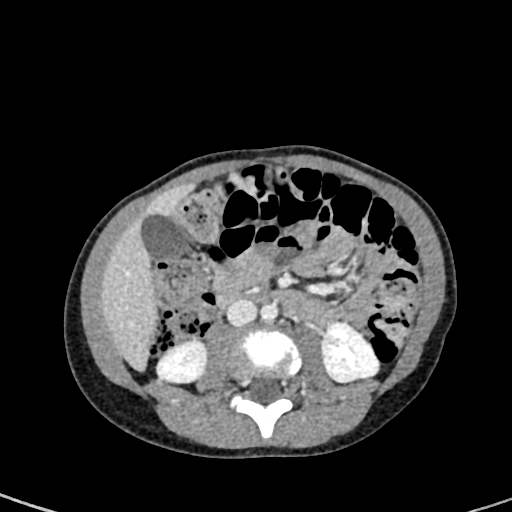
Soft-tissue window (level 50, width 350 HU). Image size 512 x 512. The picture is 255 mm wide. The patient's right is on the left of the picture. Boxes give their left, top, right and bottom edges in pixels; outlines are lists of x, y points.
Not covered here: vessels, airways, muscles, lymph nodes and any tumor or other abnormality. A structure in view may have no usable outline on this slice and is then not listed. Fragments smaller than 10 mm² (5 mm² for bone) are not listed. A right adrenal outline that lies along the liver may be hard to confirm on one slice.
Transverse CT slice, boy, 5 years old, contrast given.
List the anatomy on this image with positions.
[{"structure": "liver", "location": ["outline (137, 219) (137, 234) (149, 262) (156, 304) (147, 358) (141, 371) (127, 361) (114, 342) (106, 326) (101, 301) (102, 283) (112, 250) (123, 232)", "outline (188, 184) (195, 185) (170, 214) (160, 211) (146, 212) (148, 206) (156, 197) (169, 190)"]},
{"structure": "gallbladder", "location": ["left=140, top=213, right=184, bottom=258"]},
{"structure": "duodenum", "location": ["left=217, top=294, right=261, bottom=307"]},
{"structure": "small intestine", "location": ["outline (269, 162) (272, 163) (274, 181) (281, 186) (287, 184) (290, 192) (301, 202) (318, 198) (328, 202) (345, 181) (352, 181) (369, 188) (393, 206) (397, 222) (387, 239) (375, 240) (367, 231) (362, 231) (357, 237) (361, 252) (378, 266) (373, 306) (365, 319) (362, 333) (344, 321) (333, 321) (322, 328) (312, 321) (301, 320) (296, 315) (285, 313) (276, 299) (264, 304) (264, 291) (260, 285) (241, 293) (215, 290) (215, 272) (205, 251) (209, 245) (217, 243) (221, 235) (227, 200) (222, 180) (254, 197) (259, 191) (254, 183) (255, 177) (251, 174) (242, 177) (241, 171) (252, 163) with a hole (350, 251) (356, 254) (357, 270) (363, 271) (364, 276) (356, 291) (339, 306) (300, 290) (282, 288) (271, 291) (268, 288) (269, 279) (284, 270) (299, 276) (323, 277) (324, 264)"]},
{"structure": "large intestine", "location": ["outline (170, 259) (200, 261) (213, 290) (217, 324) (205, 338) (184, 339) (156, 357) (150, 352) (157, 322) (157, 292) (152, 263) (153, 260)", "left=172, top=182, right=224, bottom=243", "left=228, top=172, right=257, bottom=195", "left=274, top=165, right=340, bottom=200", "outline (400, 224) (410, 230) (417, 245) (422, 275) (421, 299) (408, 342) (394, 360) (382, 363) (366, 338) (366, 323) (374, 308) (381, 270) (379, 264) (362, 250) (359, 237) (366, 233) (373, 241) (384, 242) (392, 237) (393, 229)"]},
{"structure": "right kidney", "location": ["left=156, top=340, right=206, bottom=383"]},
{"structure": "left kidney", "location": ["outline (333, 323) (345, 323) (351, 326) (369, 345) (378, 361) (379, 366) (375, 374) (365, 379) (339, 382) (327, 373) (322, 359) (321, 342) (327, 328)"]},
{"structure": "bones", "location": ["outline (236, 397) (249, 400) (263, 407) (267, 407) (278, 400) (285, 399) (291, 403) (291, 407) (279, 416) (275, 421) (271, 434) (266, 437) (262, 434) (259, 426) (252, 417) (236, 409) (232, 403)", "left=244, top=332, right=300, bottom=373"]},
{"structure": "skin surface", "location": ["outline (285, 145) (324, 148) (377, 168) (416, 191) (435, 212) (451, 248) (457, 296) (451, 326) (429, 379) (415, 398) (378, 430) (352, 445) (319, 455) (202, 457) (166, 449) (127, 433) (102, 416) (87, 400) (74, 379) (66, 355) (64, 304) (72, 270) (85, 241) (101, 218) (120, 200) (188, 160) (220, 151)"]}]